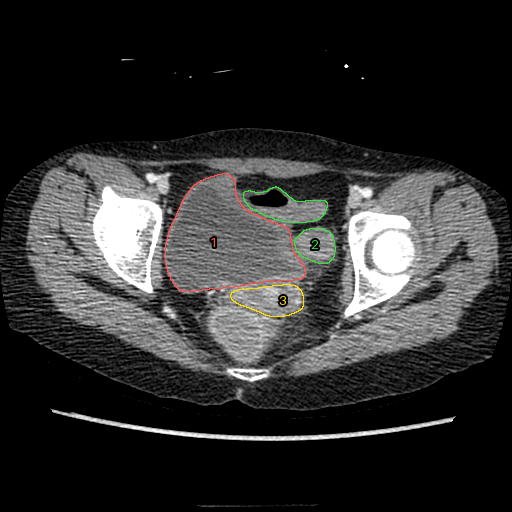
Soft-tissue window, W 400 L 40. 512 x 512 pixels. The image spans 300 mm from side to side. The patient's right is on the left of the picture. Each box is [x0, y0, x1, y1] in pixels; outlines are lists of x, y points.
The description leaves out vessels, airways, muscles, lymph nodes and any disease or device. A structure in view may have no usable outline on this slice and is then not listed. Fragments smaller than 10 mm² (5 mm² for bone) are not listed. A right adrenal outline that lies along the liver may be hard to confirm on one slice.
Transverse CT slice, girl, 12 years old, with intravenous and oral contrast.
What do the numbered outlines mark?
1: urinary bladder
2: large intestine
3: uterus and cervix
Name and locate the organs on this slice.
- Urinary bladder: outline 222,173 234,179 236,195 247,210 288,228 293,251 305,268 301,279 195,291 182,291 174,285 164,257 170,226 191,187 200,180
- Rectum: outline 219,305 235,305 249,310 266,319 272,326 273,340 266,352 254,364 246,366 235,361 210,334 207,325 208,318 212,310
- Uterus and cervix: [230, 284, 303, 316]
- Large intestine: [243, 186, 327, 222]; [294, 228, 335, 263]
- Left femoral head: [373, 232, 413, 271]
- Other bones: outline 107,187 120,197 148,200 161,211 158,239 150,262 150,292 118,275 109,266 96,243 93,220 103,203 102,193; [228, 367, 267, 382]; outline 363,211 400,215 409,222 407,228 392,227 376,232 365,241 363,248 363,263 368,270 375,270 384,276 405,274 409,277 396,294 347,316 344,312 353,299 356,279 348,240 349,222 353,216
- Skin surface: outline 228,128 306,132 366,148 424,156 446,162 490,186 510,211 511,240 510,299 491,352 481,362 412,393 316,411 274,411 237,402 195,405 150,395 47,349 10,322 1,299 1,211 12,189 35,166 63,150 90,142 167,141